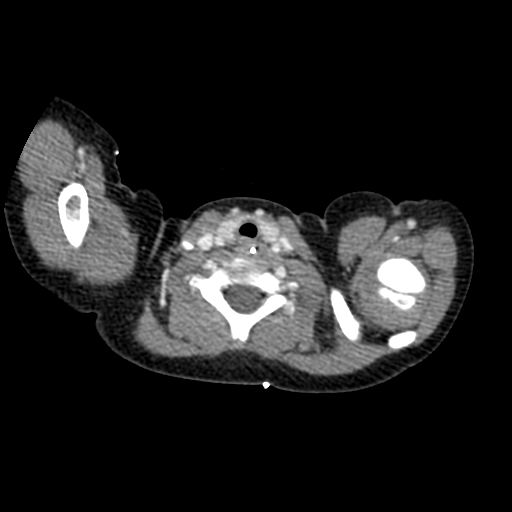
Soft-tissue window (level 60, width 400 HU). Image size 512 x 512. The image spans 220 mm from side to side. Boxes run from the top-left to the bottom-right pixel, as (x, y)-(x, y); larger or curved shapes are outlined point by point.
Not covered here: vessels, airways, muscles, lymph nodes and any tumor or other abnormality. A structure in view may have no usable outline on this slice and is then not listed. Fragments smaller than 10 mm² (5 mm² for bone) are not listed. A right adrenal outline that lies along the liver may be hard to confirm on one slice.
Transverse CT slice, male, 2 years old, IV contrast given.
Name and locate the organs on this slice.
Spinal canal: (225, 282)-(262, 313)
Esophagus: (235, 238)-(264, 256)
Bones: (58, 183)-(88, 247); outline (213, 266) (217, 270) (223, 270) (230, 279) (240, 280) (232, 281) (219, 289) (223, 298) (235, 312) (252, 314) (271, 295) (258, 286) (245, 281) (248, 274) (252, 272) (269, 273) (281, 282) (295, 282) (297, 287) (292, 291) (295, 298) (293, 309) (290, 310) (281, 305) (254, 323) (243, 341) (232, 337) (231, 327) (226, 318) (203, 297) (197, 287) (190, 284) (194, 276) (206, 279) (210, 277) (213, 273); outline (334, 290) (342, 296) (350, 313) (358, 323) (357, 337) (353, 340) (350, 339) (342, 331) (336, 318) (336, 315) (334, 313) (334, 309) (331, 302) (331, 295); (377, 258)-(425, 309); (389, 331)-(415, 348)
Skin surface: outline (58, 102) (68, 102) (81, 108) (109, 133) (117, 150) (120, 182) (133, 191) (143, 189) (154, 195) (166, 219) (173, 215) (183, 217) (202, 205) (229, 197) (263, 198) (281, 204) (295, 214) (307, 211) (319, 216) (324, 215) (325, 208) (332, 201) (353, 192) (376, 193) (394, 203) (402, 199) (431, 198) (452, 204) (464, 216) (473, 243) (471, 280) (452, 327) (428, 356) (406, 371) (377, 385) (346, 392) (306, 393) (183, 379) (145, 369) (124, 359) (101, 338) (95, 327) (97, 315) (94, 312) (83, 313) (71, 307) (28, 274) (15, 253) (3, 222) (4, 203) (26, 143) (44, 113)